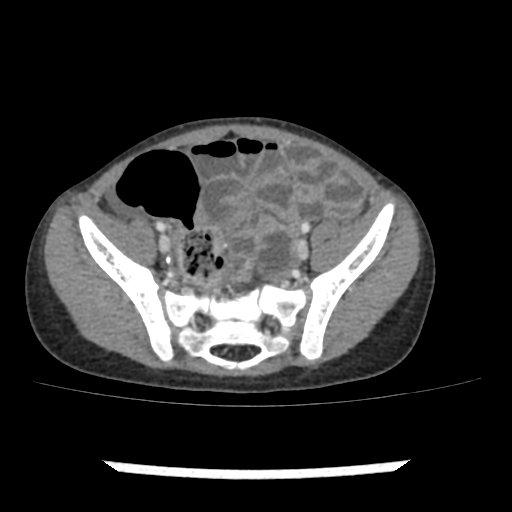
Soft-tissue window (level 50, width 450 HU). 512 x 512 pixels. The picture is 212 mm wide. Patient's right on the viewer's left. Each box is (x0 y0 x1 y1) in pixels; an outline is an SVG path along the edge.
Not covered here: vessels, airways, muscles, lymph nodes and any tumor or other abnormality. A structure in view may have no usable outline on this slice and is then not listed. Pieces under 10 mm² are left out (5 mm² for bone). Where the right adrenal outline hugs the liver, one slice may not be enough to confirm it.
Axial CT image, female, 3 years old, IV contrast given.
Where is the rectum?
Outline M199 226L209 227L217 234L221 250L230 264L227 277L216 286L204 287L186 282L177 266L176 250L180 238L188 230Z; about 4.4 cm² on this slice.
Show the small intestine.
Outline M233 136L309 146L347 169L368 191L363 209L356 216L302 221L297 248L301 261L299 266L277 284L262 282L240 294L228 285L232 262L224 250L222 238L202 220L200 203L205 181L188 149L190 145Z; about 28.7 cm² on this slice.
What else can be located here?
- Large intestine: outline M164 146L186 151L202 181L198 203L200 222L182 231L176 223L153 219L143 212L136 216L122 214L108 203L104 194L108 188L116 200L113 186L126 163L145 150Z; about 9.8 cm² on this slice
- Skeleton: outline M82 216L88 217L125 256L150 271L157 285V296L163 308L164 319L169 327L172 354L169 359H162L154 350L146 326L134 303L89 252L80 230L79 221Z; outline M265 286L301 290L305 295V303L297 311L293 324L286 329L273 314L262 312L259 315L253 323L254 327L270 339L281 336L287 345L245 368L212 363L192 354L180 342V333L184 328L203 334L216 324L217 320L208 311L197 309L186 324L180 326L172 322L165 307L167 292L192 294L197 298L220 302L235 300Z with a hole M217 343H253L261 351L250 360L229 362L209 352V348Z; outline M387 204L393 206V212L380 250L340 296L327 321L321 353L309 359L302 353L300 345L312 300L311 283L318 276L338 265L355 248Z
- Outer skin contour: outline M234 117L282 120L318 132L364 160L408 196L428 232L435 266L427 313L411 349L393 367L367 379L314 390L262 395L186 392L134 385L89 375L57 359L37 337L25 299L29 248L48 208L75 184L135 153L175 126Z